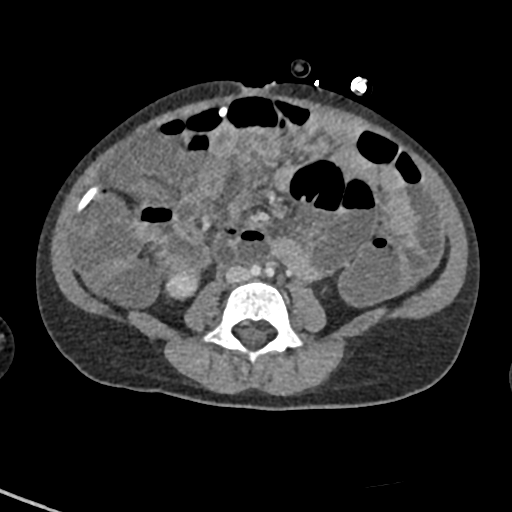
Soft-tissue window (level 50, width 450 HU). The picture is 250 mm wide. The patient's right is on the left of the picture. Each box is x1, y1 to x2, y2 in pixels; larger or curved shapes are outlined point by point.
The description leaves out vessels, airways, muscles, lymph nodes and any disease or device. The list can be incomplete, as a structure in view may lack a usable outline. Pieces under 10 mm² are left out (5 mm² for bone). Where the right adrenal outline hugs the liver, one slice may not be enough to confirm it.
CT, axial slice, male aged 3, contrast given.
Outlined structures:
Large intestine: outline [210, 106, 220, 109, 223, 123, 214, 131, 190, 132, 186, 137, 184, 148, 195, 163, 195, 171, 181, 187, 180, 196, 174, 203, 159, 205, 138, 201, 116, 190, 129, 206, 146, 238, 138, 256, 150, 260, 159, 274, 160, 288, 155, 299, 145, 307, 132, 308, 91, 291, 73, 268, 67, 245, 70, 221, 82, 195, 101, 169, 132, 140, 160, 123]; outline [377, 236, 394, 241, 407, 266, 420, 278, 406, 291, 372, 305, 356, 307, 341, 296, 338, 288, 339, 279, 367, 243]
Small intestine: outline [247, 94, 271, 96, 313, 108, 383, 132, 404, 146, 419, 165, 443, 212, 445, 241, 435, 268, 423, 276, 409, 266, 402, 248, 392, 237, 375, 233, 353, 257, 329, 275, 313, 281, 302, 279, 274, 259, 252, 265, 237, 261, 227, 266, 212, 260, 201, 269, 191, 267, 165, 276, 154, 245, 138, 220, 138, 208, 141, 205, 171, 207, 180, 200, 183, 187, 194, 176, 197, 167, 187, 149, 187, 138, 191, 134, 210, 134, 221, 129, 228, 101]
Right kidney: outline [188, 269, 194, 269, 197, 271, 197, 284, 195, 290, 193, 293, 185, 297, 175, 297, 171, 295, 166, 289, 166, 284, 168, 280, 173, 275]
Bones: outline [254, 282, 259, 282, 260, 283, 265, 284, 268, 286, 270, 286, 274, 288, 278, 292, 283, 301, 283, 303, 285, 307, 285, 310, 287, 313, 287, 318, 288, 319, 289, 326, 299, 340, 299, 344, 298, 345, 296, 346, 288, 346, 281, 351, 271, 350, 270, 351, 267, 351, 266, 352, 259, 352, 254, 358, 252, 358, 251, 357, 251, 354, 252, 353, 258, 353, 265, 346, 266, 346, 270, 342, 271, 342, 278, 335, 278, 332, 276, 328, 266, 319, 263, 319, 262, 318, 260, 319, 245, 318, 244, 319, 242, 319, 238, 321, 232, 326, 231, 328, 231, 334, 240, 343, 240, 344, 243, 347, 243, 349, 231, 349, 230, 348, 225, 347, 213, 341, 210, 341, 206, 338, 206, 337, 211, 332, 212, 332, 216, 328, 217, 328, 221, 323, 222, 321, 222, 318, 224, 314, 224, 311, 226, 308, 228, 300, 230, 297, 230, 295, 233, 292, 233, 291, 240, 286, 242, 286, 246, 284, 249, 284, 250, 283, 253, 283]
Skin surface: outline [1, 322, 8, 328, 13, 340, 13, 354, 11, 360, 2, 371, 1, 367, 6, 362, 10, 352, 10, 341, 6, 331, 1, 326]; outline [216, 80, 234, 82, 250, 89, 271, 84, 306, 84, 344, 96, 382, 116, 416, 142, 447, 173, 467, 207, 475, 230, 479, 287, 463, 344, 447, 372, 432, 385, 408, 397, 367, 407, 289, 411, 220, 407, 95, 381, 75, 367, 56, 346, 38, 307, 36, 253, 44, 221, 60, 187, 82, 157, 131, 115, 177, 90]